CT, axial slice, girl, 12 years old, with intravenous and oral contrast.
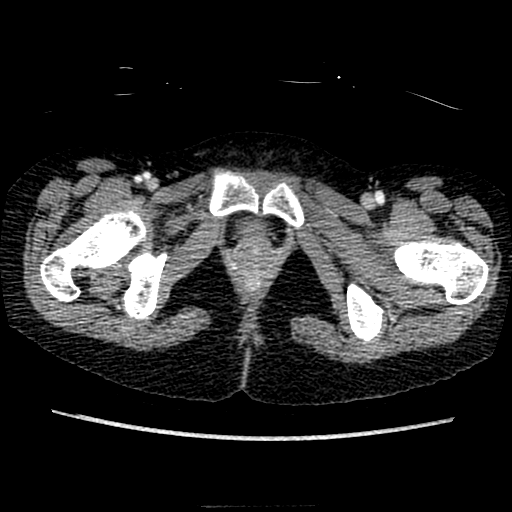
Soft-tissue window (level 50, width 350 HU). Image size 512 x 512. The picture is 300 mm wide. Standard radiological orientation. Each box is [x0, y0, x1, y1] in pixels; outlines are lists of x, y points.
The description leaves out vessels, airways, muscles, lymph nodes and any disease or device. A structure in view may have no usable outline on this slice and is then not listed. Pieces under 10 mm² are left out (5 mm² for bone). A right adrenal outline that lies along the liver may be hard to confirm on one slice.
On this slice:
Right proximal femur at outline 119,211 129,212 137,217 142,227 141,239 119,259 108,265 102,267 75,265 70,270 70,276 79,294 70,300 54,296 42,279 40,271 42,261 69,245 105,216. The rectum is at outline 246,253 261,256 267,259 271,264 269,275 264,285 260,290 255,293 248,293 242,288 234,267 234,258 239,254. Left proximal femur: outline 413,243 469,248 486,266 486,277 481,290 469,302 456,304 447,299 446,288 441,283 419,279 401,270 395,253 401,247. The other bones are at outline 143,253 148,253 154,258 162,254 165,254 167,257 158,283 156,306 147,316 137,318 131,316 127,312 123,298 131,283 131,272 128,265 134,258; outline 226,173 231,176 241,177 252,187 257,195 257,211 241,208 219,216 214,215 211,212 210,204 216,188 216,176; outline 280,184 284,184 288,188 299,204 303,216 303,222 298,227 291,224 276,213 264,213 263,204 266,195 272,190 274,190; outline 352,284 368,295 372,301 382,310 381,327 379,331 369,340 358,337 352,330 349,323 347,314 347,289. Skin surface at outline 246,130 297,136 369,171 397,164 439,164 472,172 490,182 501,193 510,211 511,240 510,299 491,352 480,363 450,379 381,399 302,407 263,403 244,395 220,401 185,401 128,389 71,365 31,341 12,324 1,299 1,211 14,183 31,166 51,154 80,146 114,146 142,153 166,152 220,134.